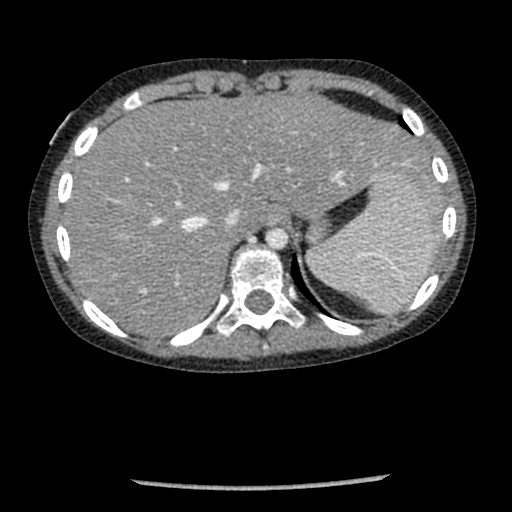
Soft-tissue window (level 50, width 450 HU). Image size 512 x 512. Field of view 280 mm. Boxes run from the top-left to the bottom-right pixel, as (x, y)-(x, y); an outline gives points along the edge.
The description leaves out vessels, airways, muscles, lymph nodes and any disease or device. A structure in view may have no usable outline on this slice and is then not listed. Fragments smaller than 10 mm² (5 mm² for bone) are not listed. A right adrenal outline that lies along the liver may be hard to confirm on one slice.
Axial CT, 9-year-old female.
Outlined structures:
| Structure | Location |
|---|---|
| Liver | outline (294, 92) (316, 94) (354, 112) (394, 124) (420, 143) (441, 194) (442, 238) (439, 249) (430, 211) (418, 186) (403, 171) (385, 168) (375, 173) (354, 194) (308, 219) (298, 216) (285, 203) (266, 201) (257, 225) (232, 244) (223, 283) (212, 307) (187, 329) (164, 336) (144, 336) (129, 330) (102, 311) (78, 282) (67, 224) (68, 203) (76, 174) (96, 138) (128, 113) (154, 102) |
| Spinal canal | (246, 289)-(271, 313) |
| Esophagus | (264, 203)-(290, 224) |
| Left lung | (292, 264)-(304, 290) |
| Spleen | outline (385, 171) (402, 173) (414, 184) (427, 208) (435, 245) (431, 263) (410, 298) (394, 313) (381, 315) (322, 281) (309, 268) (305, 253) (366, 208) (370, 183) |
| Stomach | (305, 214)-(330, 243) |
| Bones | (56, 226)-(69, 260); (58, 173)-(72, 201); outline (89, 127) (96, 128) (96, 136) (88, 149) (81, 155) (77, 155) (74, 150) (75, 142) (78, 137); outline (86, 300) (94, 304) (125, 335) (116, 335) (94, 322) (84, 309) (83, 304); (124, 92)-(141, 109); outline (222, 294) (227, 298) (227, 302) (202, 330) (200, 335) (188, 344) (177, 346) (173, 345) (171, 343) (171, 340) (176, 335) (203, 322) (214, 313) (220, 302) (220, 297); outline (257, 249) (268, 250) (277, 257) (281, 266) (280, 291) (303, 317) (303, 322) (298, 327) (290, 327) (284, 319) (276, 319) (268, 328) (264, 326) (256, 328) (242, 323) (226, 335) (220, 332) (217, 326) (234, 302) (232, 271) (241, 253) with a hole (259, 287) (268, 291) (274, 299) (272, 307) (263, 315) (251, 312) (244, 305) (246, 294); outline (320, 314) (354, 326) (359, 329) (360, 332) (354, 335) (338, 333) (331, 329) (325, 323) (320, 317); (403, 109)-(423, 135); outline (434, 275) (437, 276) (437, 283) (433, 291) (420, 305) (411, 309) (410, 306) (413, 303) (414, 298) (422, 284) (429, 277); (432, 158)-(448, 182); (443, 207)-(456, 237) |
| Skin surface | outline (190, 58) (359, 60) (390, 72) (431, 107) (456, 141) (475, 194) (475, 234) (469, 263) (454, 301) (435, 324) (414, 337) (360, 357) (309, 367) (247, 373) (202, 373) (141, 363) (100, 349) (70, 329) (44, 287) (28, 231) (30, 195) (50, 141) (67, 115) (114, 76) (140, 66) |